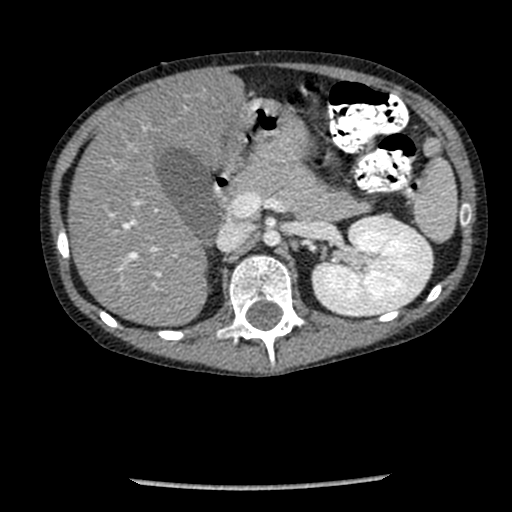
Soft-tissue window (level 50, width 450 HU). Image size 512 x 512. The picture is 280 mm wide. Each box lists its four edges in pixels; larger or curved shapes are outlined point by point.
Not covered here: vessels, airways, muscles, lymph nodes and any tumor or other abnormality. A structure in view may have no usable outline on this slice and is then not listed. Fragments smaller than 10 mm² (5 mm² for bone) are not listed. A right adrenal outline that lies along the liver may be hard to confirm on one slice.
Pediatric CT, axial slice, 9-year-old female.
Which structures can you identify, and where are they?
Spinal canal: left=247, top=301, right=281, bottom=329. Liver: outline (220, 73) (239, 78) (244, 96) (217, 167) (210, 165) (194, 146) (178, 138) (161, 139) (151, 153) (153, 176) (162, 195) (207, 256) (205, 301) (194, 318) (181, 324) (157, 326) (133, 321) (102, 304) (90, 291) (77, 267) (68, 229) (69, 201) (76, 171) (94, 137) (126, 102) (164, 84). Gallbladder: outline (170, 140) (189, 145) (201, 156) (217, 189) (223, 209) (223, 222) (216, 240) (211, 245) (200, 242) (189, 232) (171, 207) (156, 179) (153, 168) (154, 151) (160, 143). Spleen: outline (438, 157) (444, 159) (451, 168) (457, 198) (455, 225) (448, 238) (441, 242) (434, 241) (426, 236) (416, 225) (413, 217) (413, 207) (424, 172) (428, 164). Stomach: outline (262, 97) (273, 100) (296, 114) (311, 133) (317, 151) (308, 159) (258, 163) (231, 177) (222, 169) (230, 135) (243, 106) (250, 100). The pancreas is at outline (285, 163) (305, 164) (324, 190) (344, 190) (356, 200) (369, 203) (372, 210) (338, 221) (301, 219) (292, 214) (282, 199) (264, 199) (249, 191) (234, 196) (227, 209) (224, 206) (222, 194) (236, 178) (261, 164). Duodenum at left=215, top=174, right=229, bottom=189. Small intestine at left=318, top=147, right=341, bottom=166. Large intestine: left=300, top=80, right=321, bottom=95; outline (339, 80) (361, 82) (393, 94) (405, 104) (408, 124) (404, 130) (418, 146) (412, 163) (413, 174) (418, 179) (413, 201) (399, 191) (365, 192) (356, 183) (351, 166) (357, 155) (341, 149) (330, 133) (326, 94) (330, 86). Left kidney at outline (370, 216) (391, 218) (416, 230) (431, 249) (431, 273) (420, 291) (396, 308) (361, 316) (337, 313) (317, 298) (312, 271) (321, 262) (331, 262) (363, 272) (377, 255) (355, 247) (348, 237) (348, 228) (355, 221). Bones at left=57, top=233, right=68, bottom=257; left=100, top=312, right=116, bottom=327; left=159, top=331, right=182, bottom=340; outline (262, 256) (272, 258) (287, 269) (291, 306) (303, 321) (299, 325) (294, 324) (284, 335) (274, 338) (272, 362) (261, 338) (247, 339) (241, 335) (237, 343) (233, 344) (230, 338) (222, 338) (218, 335) (218, 331) (230, 327) (235, 319) (230, 294) (235, 270) (244, 261) with a hole (270, 301) (277, 303) (283, 310) (281, 320) (267, 331) (253, 327) (245, 318) (247, 308) (256, 302); left=380, top=311, right=397, bottom=321; left=427, top=285, right=440, bottom=301; left=457, top=202, right=473, bottom=227. Skin surface at outline (250, 50) (327, 52) (381, 64) (425, 88) (464, 126) (483, 173) (487, 202) (486, 246) (481, 266) (468, 292) (455, 309) (431, 330) (397, 345) (325, 365) (281, 375) (238, 377) (166, 367) (114, 352) (96, 342) (62, 307) (52, 287) (42, 251) (40, 191) (48, 159) (64, 132) (103, 93) (146, 68) (193, 56).